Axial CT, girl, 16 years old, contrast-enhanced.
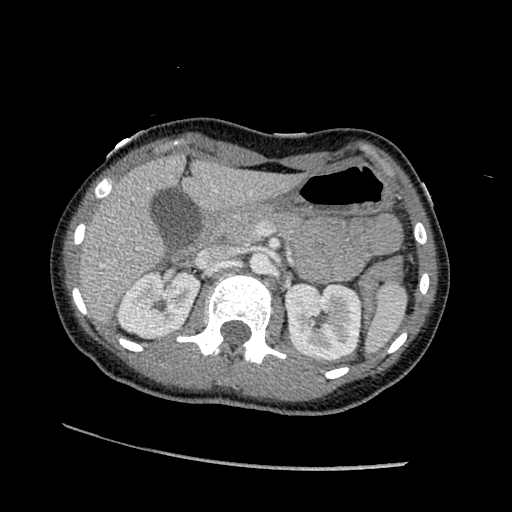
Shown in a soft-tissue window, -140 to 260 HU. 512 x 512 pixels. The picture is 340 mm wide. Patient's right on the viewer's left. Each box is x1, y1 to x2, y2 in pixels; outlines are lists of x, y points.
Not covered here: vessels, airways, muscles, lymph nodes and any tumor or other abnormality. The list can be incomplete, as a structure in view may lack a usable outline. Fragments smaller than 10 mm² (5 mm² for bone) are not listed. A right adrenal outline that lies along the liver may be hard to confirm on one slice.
Outlined structures:
Liver: outline [176, 154, 184, 155, 189, 162, 204, 160, 241, 170, 307, 175, 283, 193, 205, 214, 184, 188, 168, 185, 156, 189, 147, 201, 147, 213, 164, 254, 126, 287, 108, 323, 100, 326, 88, 311, 79, 279, 82, 248, 90, 223, 125, 173, 148, 161]
Right kidney: outline [153, 271, 160, 273, 164, 290, 179, 272, 185, 272, 196, 278, 199, 281, 199, 287, 189, 313, 179, 328, 158, 338, 145, 338, 126, 331, 118, 322, 118, 311, 127, 291, 141, 277]
Gallbladder: outline [163, 188, 179, 188, 183, 190, 194, 201, 203, 219, 202, 230, 198, 238, 190, 245, 172, 252, 165, 248, 149, 212, 151, 197]
Duodenum: outline [263, 202, 268, 203, 272, 209, 237, 219, 222, 236, 195, 254, 194, 264, 192, 267, 176, 265, 171, 262, 170, 257, 172, 255, 191, 246, 201, 237, 205, 229, 206, 219, 209, 215]
Vertebral canal: x1=220 y1=320 x2=251 y2=343
Pancreas: outline [274, 211, 293, 212, 300, 215, 303, 220, 298, 226, 283, 230, 279, 230, 270, 219, 261, 220, 254, 226, 255, 233, 261, 238, 255, 243, 235, 244, 226, 239, 226, 232, 238, 221, 251, 216]
Left kidney: outline [300, 283, 313, 286, 321, 295, 329, 284, 345, 286, 357, 295, 360, 303, 360, 324, 357, 343, 351, 353, 331, 360, 315, 360, 293, 346, 285, 293, 291, 286]
Stomach: outline [355, 163, 369, 164, 384, 177, 394, 197, 389, 208, 362, 214, 332, 214, 304, 211, 289, 204, 293, 191, 306, 178, 324, 170]
Small bowel: outline [383, 212, 395, 215, 402, 224, 403, 243, 396, 251, 370, 258, 355, 277, 345, 281, 313, 282, 298, 275, 293, 261, 293, 237, 304, 221, 318, 216, 370, 217]
Large bowel: outline [395, 255, 401, 255, 404, 259, 403, 280, 398, 282, 381, 280, 377, 283, 375, 290, 375, 308, 364, 333, 363, 306, 357, 285, 358, 280, 369, 267]
Spleen: outline [386, 283, 394, 283, 402, 286, 407, 293, 407, 303, 401, 322, 393, 335, 377, 351, 366, 355, 364, 353, 366, 334, 376, 311, 377, 291, 380, 286]
Bone: x1=72 y1=288 x2=86 y2=313; x1=74 y1=224 x2=85 y2=244; x1=95 y1=179 x2=111 y2=197; x1=119 y1=338 x2=142 y2=351; outline [242, 276, 257, 280, 269, 292, 271, 309, 264, 340, 270, 348, 285, 354, 284, 358, 269, 353, 259, 363, 247, 360, 244, 344, 251, 336, 251, 329, 240, 319, 225, 321, 220, 326, 223, 339, 217, 347, 217, 353, 205, 355, 195, 342, 177, 340, 179, 336, 201, 333, 207, 326, 209, 297, 216, 286, 222, 280]; x1=325 y1=367 x2=348 y2=378; x1=388 y1=333 x2=406 y2=352; x1=414 y1=223 x2=426 y2=243; x1=419 y1=274 x2=429 y2=294
Body surface (skin): outline [194, 117, 217, 118, 262, 132, 312, 132, 333, 128, 368, 130, 388, 139, 404, 154, 425, 186, 437, 217, 449, 261, 449, 289, 441, 319, 429, 345, 398, 381, 367, 401, 332, 415, 281, 415, 217, 403, 179, 403, 153, 397, 114, 380, 72, 342, 58, 315, 50, 281, 52, 240, 63, 211, 82, 183, 122, 140, 155, 124]